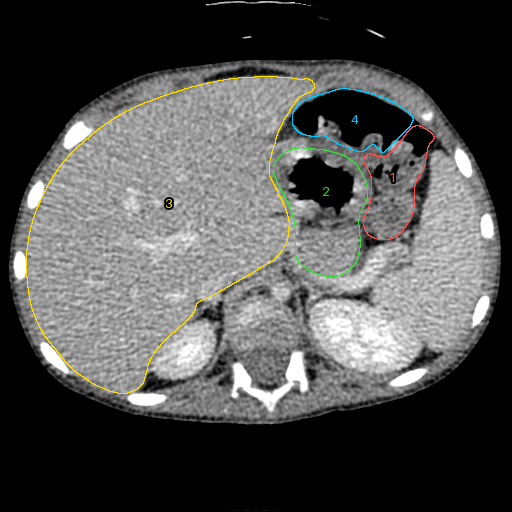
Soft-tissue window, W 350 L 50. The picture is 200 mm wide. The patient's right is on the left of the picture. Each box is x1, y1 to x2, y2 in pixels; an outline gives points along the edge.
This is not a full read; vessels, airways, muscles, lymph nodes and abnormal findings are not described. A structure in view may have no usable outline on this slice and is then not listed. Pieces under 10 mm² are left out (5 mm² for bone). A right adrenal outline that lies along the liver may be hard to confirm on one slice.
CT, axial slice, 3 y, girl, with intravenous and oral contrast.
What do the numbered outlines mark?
1: large intestine
2: stomach
3: liver
4: small intestine
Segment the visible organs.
- Spinal canal: outline [265, 349, 275, 350, 279, 352, 285, 359, 285, 368, 282, 374, 274, 382, 268, 384, 257, 381, 250, 374, 246, 367, 246, 360, 249, 356, 255, 352]
- Liver: outline [254, 76, 308, 78, 314, 83, 312, 91, 299, 97, 283, 120, 269, 162, 269, 175, 289, 221, 283, 249, 269, 263, 199, 301, 192, 315, 155, 351, 143, 383, 137, 389, 117, 393, 91, 383, 75, 372, 47, 340, 30, 304, 26, 277, 27, 242, 34, 213, 48, 183, 79, 144, 126, 110, 191, 86]; 86.4 cm²
- Spleen: outline [434, 152, 450, 159, 465, 180, 477, 209, 482, 242, 482, 272, 473, 309, 454, 344, 440, 352, 431, 348, 409, 323, 372, 298, 377, 287, 412, 253, 429, 191, 430, 163]; 18.3 cm²
- Stomach: outline [298, 147, 324, 149, 348, 157, 358, 166, 366, 182, 367, 198, 358, 221, 360, 247, 357, 260, 348, 271, 337, 276, 314, 273, 301, 265, 295, 256, 292, 212, 276, 181, 273, 165, 283, 152]; 13.6 cm²
- Small intestine: outline [339, 88, 360, 90, 386, 98, 405, 109, 413, 120, 384, 152, 373, 144, 363, 151, 356, 151, 323, 135, 305, 135, 294, 128, 292, 113, 301, 101]; 8.3 cm²
- Large intestine: outline [415, 125, 430, 131, 434, 138, 427, 148, 425, 165, 414, 186, 413, 212, 397, 236, 390, 239, 371, 237, 363, 226, 371, 196, 371, 177, 363, 158, 367, 153, 386, 156]; 7.5 cm²
- Right adrenal gland: x1=199 y1=300 x2=217 y2=316
- Left adrenal gland: outline [310, 287, 316, 287, 324, 290, 334, 291, 337, 293, 324, 293, 317, 295, 309, 304, 307, 311, 305, 311, 306, 299]
- Right kidney: outline [201, 320, 209, 322, 215, 331, 215, 344, 206, 365, 197, 373, 182, 379, 164, 379, 158, 376, 154, 372, 154, 361, 160, 349, 184, 327]; 3.9 cm²
- Left kidney: outline [327, 298, 358, 301, 395, 318, 419, 337, 422, 342, 419, 354, 408, 365, 386, 372, 360, 371, 333, 359, 319, 345, 308, 321, 310, 308]; 9.3 cm²
- Bones: x1=13 y1=252 x2=25 y2=278; x1=28 y1=182 x2=43 y2=207; x1=41 y1=343 x2=67 y2=372; x1=64 y1=122 x2=91 y2=148; x1=129 y1=393 x2=164 y2=405; outline [295, 353, 301, 354, 304, 376, 307, 382, 306, 389, 303, 391, 300, 388, 300, 381, 293, 379, 292, 385, 276, 400, 272, 409, 269, 409, 261, 399, 250, 394, 241, 386, 238, 387, 237, 395, 235, 397, 232, 395, 232, 391, 234, 389, 234, 366, 236, 364, 241, 365, 249, 376, 249, 386, 251, 388, 271, 395, 276, 390, 289, 382, 286, 377, 286, 372, 291, 357]; x1=391 y1=369 x2=424 y2=386; x1=423 y1=114 x2=431 y2=119; x1=455 y1=150 x2=471 y2=176; x1=473 y1=296 x2=488 y2=324; x1=480 y1=214 x2=493 y2=236
- Skin surface: outline [250, 58, 341, 58, 367, 62, 404, 76, 429, 95, 475, 158, 497, 216, 501, 273, 495, 305, 483, 334, 448, 375, 416, 393, 371, 407, 287, 423, 232, 425, 158, 419, 113, 409, 72, 391, 57, 381, 36, 357, 18, 319, 10, 289, 10, 240, 22, 195, 34, 169, 76, 112, 114, 86, 156, 70]